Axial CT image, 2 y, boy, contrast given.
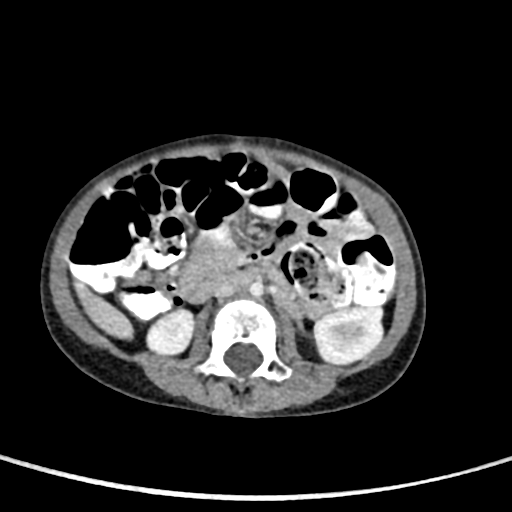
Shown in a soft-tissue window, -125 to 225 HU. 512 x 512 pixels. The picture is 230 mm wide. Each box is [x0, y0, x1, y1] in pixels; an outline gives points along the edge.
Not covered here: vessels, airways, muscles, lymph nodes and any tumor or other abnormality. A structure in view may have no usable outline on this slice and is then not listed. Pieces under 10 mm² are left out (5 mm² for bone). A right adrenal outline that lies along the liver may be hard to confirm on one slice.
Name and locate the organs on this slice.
[{"structure": "large intestine", "location": ["outline 108,190 126,190 137,199 133,229 141,241 142,256 171,305 148,322 138,320 104,293 85,285 68,265 68,249 80,220 93,200", "outline 306,166 323,170 333,176 364,208 367,215 365,219 361,223 356,223 332,207 319,213 312,213 293,203 281,204 270,189 272,180 291,170", "outline 373,234 384,235 395,259 395,287 382,303 335,307 317,314 290,286 279,268 282,253 295,242 315,242 335,259 344,241"]},
{"structure": "liver", "location": ["outline 73,279 80,282 98,297 112,305 126,316 133,328 133,337 127,340 112,335 97,326 82,306 74,288 72,281"]},
{"structure": "small intestine", "location": ["outline 217,151 252,152 279,163 285,171 273,176 268,188 281,206 294,206 313,215 332,209 356,225 368,221 375,227 375,231 366,235 344,239 334,257 317,241 304,238 288,243 279,253 276,260 279,273 315,318 296,321 280,302 277,287 262,275 256,276 244,291 224,283 205,302 188,302 176,308 159,285 144,256 143,241 134,225 140,204 138,197 126,188 108,186 129,170 160,158"]},
{"structure": "right kidney", "location": ["[146, 309, 194, 355]"]},
{"structure": "left kidney", "location": ["outline 374,305 379,305 383,310 380,319 383,335 378,344 361,359 347,365 337,365 324,360 315,342 315,321 332,310"]},
{"structure": "bones", "location": ["outline 238,300 254,302 262,306 270,315 275,326 276,358 289,366 291,370 289,377 270,379 256,375 255,372 264,357 254,343 246,340 234,342 223,354 223,361 231,371 230,375 217,375 201,369 212,351 212,333 218,313 227,304"]},
{"structure": "skin surface", "location": ["outline 206,133 272,136 304,145 362,172 385,189 400,207 421,259 426,294 425,320 409,365 382,393 346,409 315,415 263,418 213,415 157,405 120,393 85,374 57,346 42,311 40,274 48,238 63,209 87,182 110,166 140,152"]}]